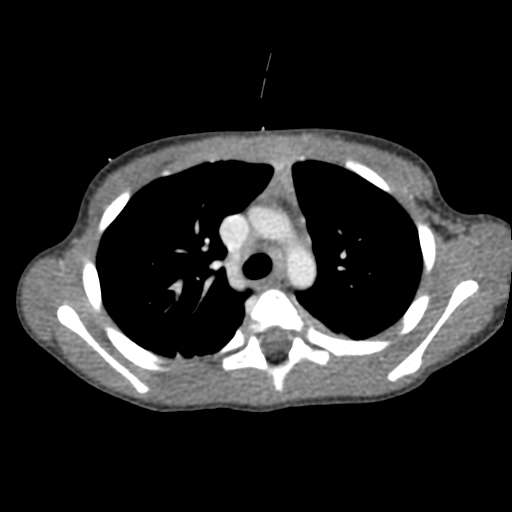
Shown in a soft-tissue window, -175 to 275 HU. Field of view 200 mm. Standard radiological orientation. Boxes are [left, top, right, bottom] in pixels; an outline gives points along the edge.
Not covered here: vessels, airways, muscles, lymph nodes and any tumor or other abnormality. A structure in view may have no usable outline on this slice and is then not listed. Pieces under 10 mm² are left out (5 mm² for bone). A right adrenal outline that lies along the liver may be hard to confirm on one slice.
Axial CT image, male, younger than 2 years, with intravenous and oral contrast.
On this slice:
[{"structure": "right lung", "location": ["outline 231,160 266,165 267,183 240,211 225,215 219,222 217,234 225,253 207,265 210,273 203,280 196,304 204,299 217,272 223,269 232,290 238,294 248,293 241,302 241,322 229,340 210,353 186,356 177,350 173,355 164,355 148,349 124,332 104,304 96,264 102,237 131,199 155,180 201,164 with a hole 178,277 184,279 184,287 180,298 174,302 173,292 166,288"]},
{"structure": "thymus", "location": ["outline 283,165 288,165 291,167 291,180 293,191 299,210 305,219 304,227 310,239 310,243 304,235 295,210 285,199 278,195 271,195 253,203 265,192 270,185 275,169"]},
{"structure": "esophagus", "location": ["[257, 272, 285, 291]"]},
{"structure": "spinal canal", "location": ["outline 273,328 278,328 284,331 288,335 290,340 290,348 288,353 284,357 279,359 272,359 267,357 264,354 262,348 262,342 265,335"]},
{"structure": "left lung", "location": ["outline 307,160 339,166 385,192 406,212 417,232 422,263 415,293 397,320 368,337 354,339 332,330 298,300 297,292 310,288 318,274 312,239 292,176 292,167"]},
{"structure": "bones", "location": ["outline 63,305 68,305 77,314 86,331 98,345 146,386 146,391 139,392 124,375 105,360 80,335 64,325 58,319 57,311", "[83, 262, 100, 310]", "[100, 192, 128, 230]", "outline 106,328 114,329 133,343 156,357 158,360 155,363 159,369 143,368 129,360 113,344 108,336", "[222, 330, 243, 351]", "outline 310,327 322,334 338,339 380,341 387,342 387,344 378,351 360,355 336,355 329,350 327,352 328,359 324,364 302,358 294,363 284,375 281,389 276,388 273,376 266,369 251,366 225,369 223,366 224,359 243,350 252,336 258,341 259,348 269,369 284,366 289,361 289,351 293,340 297,337 314,351 326,351 324,347 309,340 307,335", "outline 271,289 278,290 284,294 294,307 303,323 299,330 287,329 279,325 271,325 262,330 254,330 251,327 253,324 257,323 251,316 258,305 259,297 264,292", "outline 348,161 360,164 373,171 387,184 389,189 383,189 348,167 346,165", "outline 467,280 474,281 478,286 477,289 457,305 439,327 425,347 421,355 421,363 419,367 415,371 404,374 394,380 389,379 388,375 420,345 434,328 445,311 456,286 461,282", "[401, 296, 428, 333]", "[419, 225, 435, 270]"]},
{"structure": "skin surface", "location": ["outline 287,128 348,130 395,142 412,151 427,165 453,205 510,223 511,272 507,300 510,308 488,339 413,389 379,401 272,411 160,411 130,403 92,386 50,355 26,331 17,309 17,289 22,274 36,256 69,230 88,186 109,162 132,148 171,136"]}]